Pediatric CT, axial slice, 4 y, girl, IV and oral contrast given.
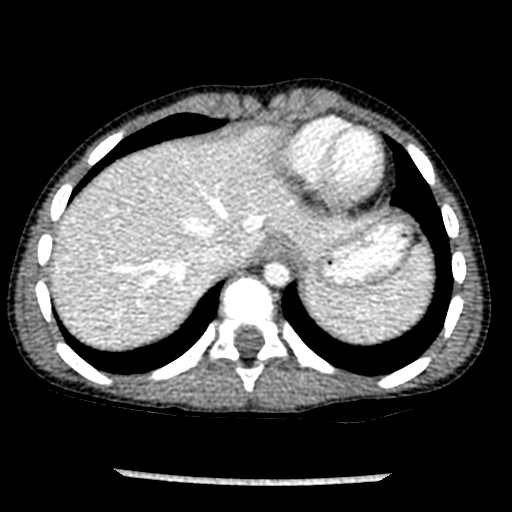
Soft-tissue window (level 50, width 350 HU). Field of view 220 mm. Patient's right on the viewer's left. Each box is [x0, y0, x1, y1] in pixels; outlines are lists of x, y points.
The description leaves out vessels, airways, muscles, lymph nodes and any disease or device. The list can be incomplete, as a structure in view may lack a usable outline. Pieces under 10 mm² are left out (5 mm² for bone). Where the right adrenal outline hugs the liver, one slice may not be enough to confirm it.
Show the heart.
Outline 326,115 367,127 377,137 381,148 382,171 378,186 343,209 333,207 304,187 292,175 284,159 286,146 300,126.
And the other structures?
Liver: outline 257,124 278,124 282,127 277,148 281,177 312,210 342,217 358,216 380,206 387,206 391,211 303,266 300,265 297,245 286,234 276,232 266,236 249,265 228,271 218,278 198,298 181,324 157,341 130,349 103,350 75,338 57,313 50,279 56,233 75,198 104,169 136,152 185,137 203,141 226,140
Right lung: outline 215,287 218,289 217,307 214,316 202,333 181,354 157,367 129,373 108,371 87,361 68,343 67,337 70,336 92,350 109,353 126,353 157,344 179,330 202,298; outline 176,114 198,114 213,120 218,120 220,124 212,129 163,139 130,151 115,158 95,174 88,177 93,167 121,141 160,120
Spinal canal: [235, 330, 262, 355]
Esophagus: [264, 242, 286, 260]
Left lung: outline 390,140 406,152 439,210 449,248 451,289 439,330 415,358 383,373 361,373 333,363 309,346 285,316 282,299 291,285 304,311 320,330 335,341 356,348 371,348 397,340 414,330 426,317 436,294 436,254 417,218 392,201 397,171
Spleen: outline 426,243 434,261 431,295 418,321 401,335 372,344 349,343 322,326 310,311 302,293 302,279 307,272 313,271 331,286 369,288 391,278 414,248
Stomach: outline 396,215 409,218 415,226 416,234 386,275 368,284 348,285 331,282 320,274 320,261 330,250 375,223
Skeleton: [35, 281, 50, 320]; [37, 234, 52, 264]; [51, 184, 71, 220]; outline 60,344 65,344 68,346 98,373 106,377 109,380 109,383 99,383 93,381 74,369 63,359 57,351 57,347; [89, 134, 121, 163]; outline 211,324 214,325 214,336 201,353 195,365 168,378 159,379 154,377 154,374 158,370 176,360 188,351 201,338; outline 249,277 267,289 272,308 264,319 275,325 277,338 284,347 285,353 264,359 259,358 258,354 265,344 263,332 255,324 241,322 232,331 234,335 233,346 238,356 235,359 214,357 211,350 219,339 219,327 227,320 233,319 224,311 225,292 234,282; [237, 365, 262, 391]; outline 286,323 312,352 331,367 332,369 330,371 323,372 308,365 302,365 299,362 293,349 284,337 283,330 284,325; outline 422,358 428,358 427,364 420,372 413,377 392,387 383,387 380,385 380,382 386,377; [408, 145, 434, 183]; [442, 205, 458, 236]; [445, 296, 462, 337]; [452, 252, 465, 282]
Outer skin contour: outline 303,77 327,78 349,84 392,107 424,136 455,179 477,229 490,289 487,335 470,367 453,382 428,393 341,403 298,413 196,414 137,407 68,391 37,375 17,346 5,299 14,255 28,215 42,189 67,157 111,120 172,92 199,85 261,84